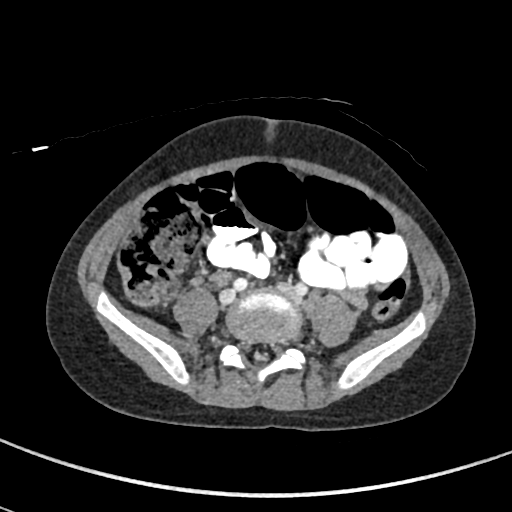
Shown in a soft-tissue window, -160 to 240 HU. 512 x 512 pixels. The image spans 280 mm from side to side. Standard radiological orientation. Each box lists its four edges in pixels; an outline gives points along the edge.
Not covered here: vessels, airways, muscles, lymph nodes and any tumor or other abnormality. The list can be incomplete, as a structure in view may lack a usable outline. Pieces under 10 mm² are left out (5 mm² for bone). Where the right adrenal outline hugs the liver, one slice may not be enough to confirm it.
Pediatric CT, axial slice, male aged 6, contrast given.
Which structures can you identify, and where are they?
[{"structure": "large intestine", "location": ["outline (190, 181) (199, 189) (197, 206) (211, 219) (211, 239) (193, 258) (184, 285) (171, 305) (146, 308) (131, 303) (125, 296) (117, 269) (120, 241) (133, 217) (149, 198) (168, 186)", "outline (255, 160) (281, 162) (303, 183) (306, 175) (313, 174) (361, 190) (368, 197) (366, 223) (358, 229) (334, 233) (313, 219) (308, 205) (305, 224) (297, 232) (281, 231) (266, 225) (246, 210) (235, 187) (237, 169)", "outline (407, 265) (409, 265) (410, 268) (410, 281) (403, 302) (391, 318) (386, 321) (377, 320) (371, 314) (371, 309) (377, 295) (382, 289) (396, 279)"]},
{"structure": "small intestine", "location": ["outline (225, 169) (233, 171) (234, 191) (239, 203) (265, 229) (275, 245) (269, 274) (264, 279) (242, 269) (216, 266) (207, 256) (206, 249) (214, 236) (214, 228) (211, 215) (198, 203) (200, 186) (194, 178)", "outline (370, 198) (377, 199) (393, 215) (405, 242) (408, 259) (401, 271) (379, 290) (370, 285) (367, 288) (368, 304) (361, 309) (328, 289) (303, 281) (298, 275) (297, 263) (314, 227) (333, 235) (363, 229) (369, 222)"]},
{"structure": "skeleton", "location": ["outline (101, 294) (104, 294) (109, 302) (135, 326) (164, 342) (177, 353) (187, 375) (187, 380) (184, 383) (175, 379) (147, 349) (98, 310) (98, 299)", "left=220, top=346, right=242, bottom=367", "left=243, top=294, right=289, bottom=310", "outline (290, 349) (298, 350) (303, 356) (303, 360) (298, 367) (287, 367) (269, 373) (262, 379) (259, 377) (259, 374) (262, 370) (279, 359)", "outline (419, 314) (423, 316) (425, 326) (421, 333) (382, 359) (362, 379) (353, 385) (349, 387) (342, 387) (340, 385) (339, 381) (344, 371) (353, 360) (395, 337) (402, 332)"]},
{"structure": "outer skin contour", "location": ["outline (239, 114) (310, 122) (356, 138) (375, 151) (406, 182) (438, 222) (465, 272) (473, 300) (475, 331) (465, 367) (450, 391) (437, 403) (394, 423) (346, 431) (189, 427) (147, 421) (109, 409) (86, 394) (66, 373) (48, 336) (46, 302) (54, 270) (73, 233) (120, 181) (165, 143) (204, 122)"]}]